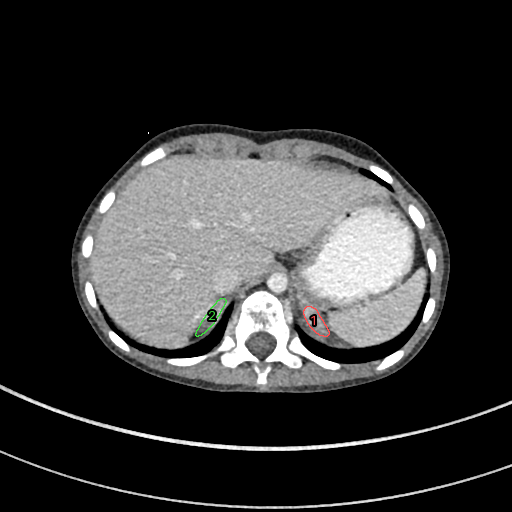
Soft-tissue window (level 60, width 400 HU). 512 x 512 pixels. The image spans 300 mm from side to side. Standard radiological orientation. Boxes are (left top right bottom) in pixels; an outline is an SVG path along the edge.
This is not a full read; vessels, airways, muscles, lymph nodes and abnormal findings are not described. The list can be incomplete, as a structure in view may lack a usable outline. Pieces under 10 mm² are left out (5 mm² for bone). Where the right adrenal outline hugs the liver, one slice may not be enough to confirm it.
Axial CT, female aged 9, contrast given.
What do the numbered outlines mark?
1: left kidney
2: right adrenal gland
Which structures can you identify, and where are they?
| Organ or tissue | Where |
|---|---|
| Liver | outline M179 157L291 162L351 173L380 185L389 198L366 197L347 203L309 242L276 251L268 270L218 296L183 346L160 348L134 338L107 312L94 284L91 252L103 218L126 185L149 165Z |
| Right lung | outline M224 320L225 328L220 339L205 353L200 355H193L191 357H172L160 353L179 352L200 342L206 338Z |
| Right adrenal gland | outline M220 298H224L226 302L216 320L204 333L196 336L195 333L201 321L210 308Z |
| Spinal canal | (247 331 275 357) |
| Left adrenal gland | (293 281 318 309) |
| Stomach | outline M363 200L391 202L406 216L415 237L411 269L393 287L364 301L342 307L320 305L297 276L294 265L338 213Z |
| Left lung | outline M415 322L416 326L412 334L399 348L383 357L355 363L333 361L321 357L307 348L300 338L301 331L315 341L330 348L339 350L363 349L379 346L395 339Z |
| Left kidney | outline M306 306H311L317 310L329 331V334L327 336L319 335L309 326L303 314V310Z |
| Spleen | outline M420 267L425 269L422 299L410 322L395 336L380 343L355 346L329 327L327 320L329 313L362 304L393 290Z |
| Skeleton | (82 236 93 257); (85 282 96 307); (99 192 114 212); (109 331 129 351); (141 148 164 165); (168 356 205 366); outline M260 291L271 294L281 304L289 332L285 346L290 354L300 360L299 367H290L281 361H266V358L275 349L277 341L271 333L260 330L252 332L244 342L248 351L257 359L256 362L246 360L234 367L225 366L222 363L221 357L227 352L230 353L235 346L227 350L218 349L227 335L235 344L237 342L235 328L240 317L241 306L249 296Z; (255 367 270 384); outline M295 337L298 338L300 343L309 352L320 358L336 363L339 365V367L333 370L325 368L309 358L291 350L289 346Z; (370 166 392 183); (377 350 403 369); (408 205 424 228); (423 298 434 322); (427 248 436 271) |
| Outer skin contour | outline M202 123L252 130L312 128L345 134L375 150L423 198L445 236L449 275L437 321L422 346L404 365L380 379L329 391H214L148 373L121 358L99 337L82 310L72 278V246L80 221L101 188L146 142L166 130Z |